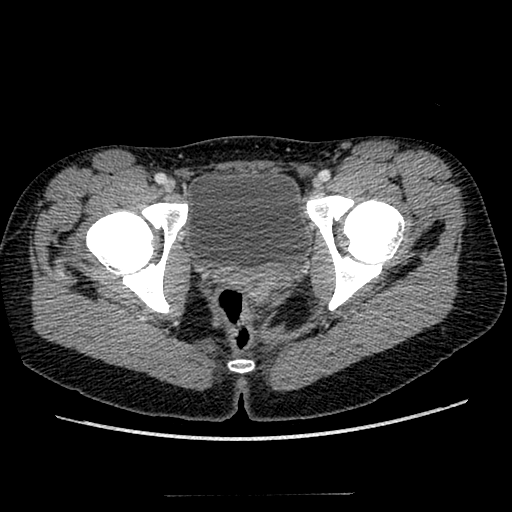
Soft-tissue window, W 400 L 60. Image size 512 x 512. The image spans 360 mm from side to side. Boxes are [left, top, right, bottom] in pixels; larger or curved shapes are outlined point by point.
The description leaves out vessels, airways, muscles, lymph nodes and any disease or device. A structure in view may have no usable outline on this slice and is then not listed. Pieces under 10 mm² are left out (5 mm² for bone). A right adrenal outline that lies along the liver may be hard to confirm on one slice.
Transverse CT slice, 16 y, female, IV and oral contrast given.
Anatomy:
The urinary bladder is at outline 214,173 280,173 297,183 312,240 311,257 302,268 285,273 252,273 194,264 186,241 188,189 197,177; 56.1 cm². Rectum: [213, 284, 256, 354]; 10.6 cm². Uterus and cervix at [249, 278, 274, 302]; 2.4 cm². Right proximal femur: outline 117,212 127,212 139,217 151,233 153,247 151,255 140,268 128,273 115,273 108,269 86,242 86,234 92,225 101,218; 15.5 cm². Left proximal femur at outline 371,201 381,202 394,208 402,217 404,224 402,238 394,253 389,258 378,262 369,262 354,256 349,249 350,239 344,230 346,218 350,212 358,205; 14.3 cm². Other bones at outline 158,203 179,203 187,206 185,222 175,237 165,263 162,285 168,305 168,311 165,313 153,310 122,282 124,274 140,269 147,262 157,264 162,257 164,230 161,227 155,227 150,222 147,223 140,217 144,208; [229, 360, 253, 372]; outline 326,196 348,197 355,205 346,216 344,214 338,219 332,220 331,232 338,253 342,257 351,254 365,262 381,262 383,264 375,277 333,309 329,307 336,285 332,257 319,228 310,218 306,208 307,203 312,198. The skin surface is at outline 224,136 277,136 312,142 360,136 398,136 423,140 449,152 466,168 477,185 503,259 509,288 496,321 481,336 430,371 373,403 325,417 282,423 256,421 241,411 222,421 182,421 140,415 85,397 30,369 12,332 1,295 0,271 1,232 25,188 53,163 90,148 116,144 183,146.